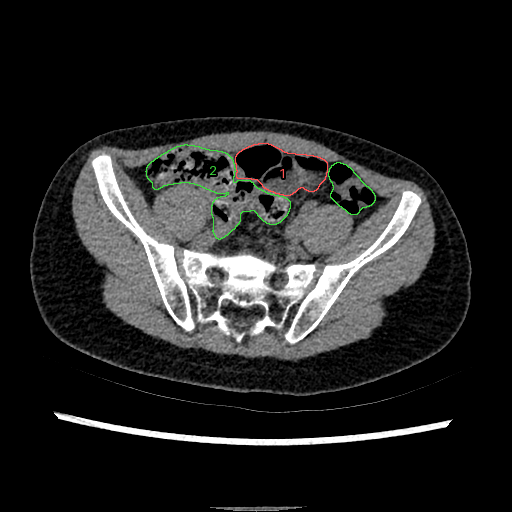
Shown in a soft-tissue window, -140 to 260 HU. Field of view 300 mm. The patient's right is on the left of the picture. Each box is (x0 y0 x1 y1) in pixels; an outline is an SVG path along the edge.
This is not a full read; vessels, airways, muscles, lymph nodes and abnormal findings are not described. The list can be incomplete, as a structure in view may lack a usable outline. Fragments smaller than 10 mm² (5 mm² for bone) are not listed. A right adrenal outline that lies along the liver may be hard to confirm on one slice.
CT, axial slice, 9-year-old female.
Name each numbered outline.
1: small bowel
2: large bowel
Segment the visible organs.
- Small bowel: outline M258 143H268L288 153L313 155L324 159L327 162L325 179L314 191H308L301 187L290 195H283L264 188L256 179L237 178L236 154L242 149Z
- Large bowel: outline M184 144L227 153L234 163L233 181L250 180L268 193L287 198L290 201L287 215L280 222L269 224L253 210L243 211L235 228L224 237L216 238L212 231L211 205L214 199L225 193H216L188 182L154 189L146 176V167L151 161Z; (328 162 375 214)
- Bone: outline M102 155L110 158L119 190L138 225L158 243L173 247L176 269L186 288L193 322L190 330L181 326L165 306L142 242L112 213L104 201L92 165V161Z; outline M184 250L209 254L219 259L244 255L266 262L274 267L263 278L264 285L270 291L285 288L289 280L286 270L292 265H313L315 270L307 285L300 287L302 293L299 299L288 306L281 329L267 325L254 333L256 324L264 318L265 307L261 303L244 307L229 298H223L219 314L224 319L226 333L215 319L205 323L198 319L196 295L190 288V278L183 265Z with a hole M215 264L229 273L223 282L209 280L204 273L208 266Z; outline M405 191L413 192L420 199L405 231L395 243L352 274L312 330L293 343L288 341L285 336L302 302L316 286L324 268L327 265L348 263L370 247L387 227Z
- Body surface (skin): outline M212 116L273 118L338 130L392 150L427 171L442 189L459 221L471 265L469 306L461 326L449 342L427 359L387 377L340 391L289 396L224 391L142 375L90 357L55 336L36 306L30 278V255L38 211L57 171L83 144L106 132Z